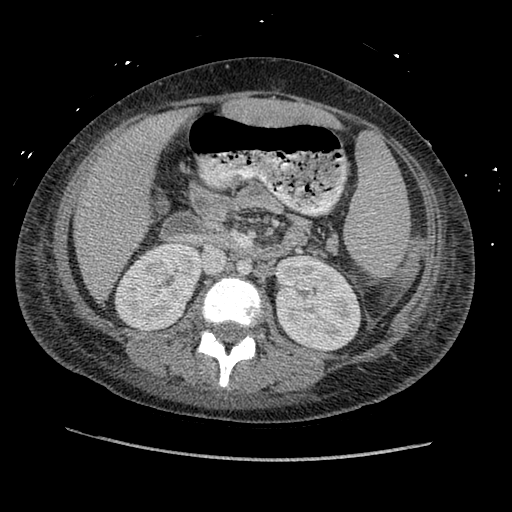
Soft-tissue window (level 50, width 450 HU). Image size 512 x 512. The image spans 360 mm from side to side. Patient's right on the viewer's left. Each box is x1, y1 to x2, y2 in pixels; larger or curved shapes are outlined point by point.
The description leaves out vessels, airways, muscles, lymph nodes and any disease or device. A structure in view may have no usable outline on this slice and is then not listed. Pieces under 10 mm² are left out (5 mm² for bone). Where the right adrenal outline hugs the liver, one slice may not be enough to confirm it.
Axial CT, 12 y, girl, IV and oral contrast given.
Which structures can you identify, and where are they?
[{"structure": "liver", "location": ["outline [194, 104, 200, 106, 199, 114, 170, 138, 157, 160, 151, 185, 149, 224, 121, 270, 107, 301, 101, 303, 84, 281, 74, 243, 74, 214, 82, 184, 102, 151, 131, 124, 147, 116]", "outline [240, 98, 273, 99, 308, 104, 333, 115, 342, 124, 344, 129, 337, 130, 305, 122, 280, 126, 260, 126, 226, 116, 222, 113, 221, 107, 225, 102]"]},
{"structure": "spleen", "location": ["outline [365, 130, 373, 131, 389, 149, 401, 174, 409, 203, 407, 250, 397, 270, 386, 279, 375, 279, 364, 272, 352, 259, 343, 239, 344, 224, 357, 186, 355, 144, 358, 135]"]},
{"structure": "stomach", "location": ["outline [206, 115, 224, 116, 262, 128, 310, 124, 334, 132, 343, 145, 348, 166, 345, 187, 336, 207, 322, 216, 303, 215, 282, 202, 258, 179, 247, 182, 233, 193, 206, 185, 198, 174, 190, 145, 192, 126]"]},
{"structure": "pancreas", "location": ["x1=206 y1=221 x2=224 y2=232"]},
{"structure": "duodenum", "location": ["outline [179, 214, 191, 214, 197, 217, 201, 221, 205, 232, 213, 238, 233, 240, 245, 247, 268, 247, 277, 245, 281, 249, 280, 253, 271, 259, 259, 260, 240, 255, 211, 243, 195, 245, 185, 241, 163, 240, 160, 233, 164, 222, 168, 218]"]},
{"structure": "small intestine", "location": ["outline [191, 181, 198, 182, 212, 192, 230, 197, 237, 195, 252, 182, 257, 182, 283, 206, 286, 212, 312, 221, 313, 226, 307, 243, 296, 247, 291, 253, 285, 254, 281, 241, 292, 222, 284, 215, 273, 213, 264, 208, 243, 209, 226, 222, 202, 218, 190, 204, 187, 186]", "x1=325 y1=231 x2=339 y2=256"]},
{"structure": "large intestine", "location": ["x1=152 y1=187 x2=171 y2=216", "outline [417, 236, 421, 236, 425, 244, 423, 259, 419, 271, 408, 287, 400, 295, 396, 297, 390, 297, 388, 295, 390, 284, 399, 271, 408, 254, 412, 240]"]},
{"structure": "right kidney", "location": ["outline [165, 243, 186, 244, 197, 250, 201, 264, 198, 281, 183, 312, 172, 324, 156, 330, 134, 328, 116, 310, 116, 289, 132, 264, 152, 248]"]},
{"structure": "left kidney", "location": ["outline [296, 255, 314, 258, 331, 267, 345, 279, 355, 294, 360, 311, 359, 326, 353, 338, 341, 347, 332, 350, 307, 347, 293, 340, 280, 325, 276, 310, 276, 267, 282, 259]"]},
{"structure": "bones", "location": ["outline [206, 331, 213, 334, 218, 342, 219, 349, 226, 355, 229, 355, 234, 346, 236, 346, 247, 336, 252, 338, 254, 341, 254, 354, 250, 358, 240, 360, 234, 364, 229, 373, 228, 381, 225, 386, 222, 386, 219, 383, 220, 366, 218, 360, 215, 357, 198, 350, 201, 343, 202, 335]", "x1=203 y1=278 x2=260 y2=325"]},
{"structure": "skin surface", "location": ["outline [254, 56, 285, 58, 317, 66, 360, 86, 396, 110, 428, 142, 450, 177, 467, 214, 473, 239, 475, 276, 471, 302, 465, 321, 445, 354, 423, 376, 401, 391, 348, 413, 312, 421, 236, 423, 177, 415, 128, 401, 53, 359, 28, 328, 16, 293, 16, 248, 30, 201, 56, 157, 88, 123, 122, 98, 155, 80, 211, 62]"]}]